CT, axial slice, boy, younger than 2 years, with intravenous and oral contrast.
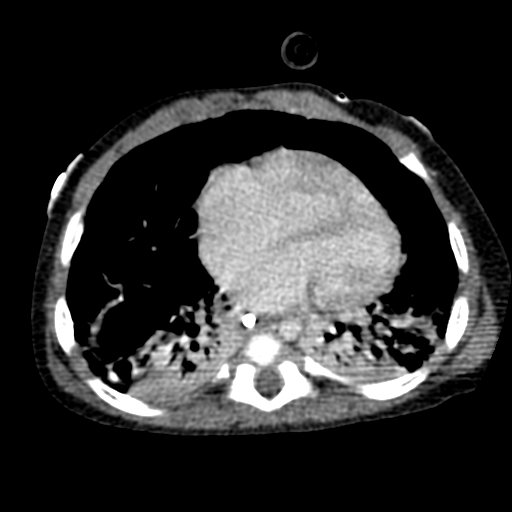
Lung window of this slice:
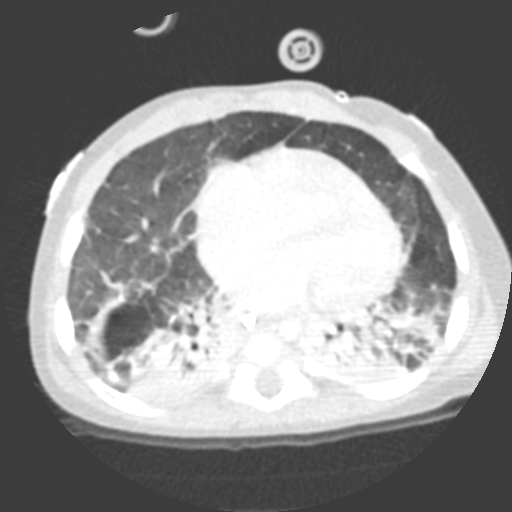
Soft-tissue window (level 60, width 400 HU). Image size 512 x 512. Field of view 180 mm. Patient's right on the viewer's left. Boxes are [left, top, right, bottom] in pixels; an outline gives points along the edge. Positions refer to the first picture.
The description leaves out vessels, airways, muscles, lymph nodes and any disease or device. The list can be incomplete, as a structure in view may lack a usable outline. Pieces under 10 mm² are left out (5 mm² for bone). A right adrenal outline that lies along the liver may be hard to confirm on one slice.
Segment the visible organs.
- Right lung: outline 241,110 278,112 281,115 281,140 269,149 239,161 224,163 209,172 192,204 196,224 189,237 195,242 197,258 211,285 203,295 190,304 181,305 171,316 171,322 179,320 182,323 181,330 157,328 128,357 129,369 122,374 114,361 104,361 97,352 107,309 103,309 89,324 89,334 81,342 76,337 76,322 67,298 72,259 85,230 92,198 112,167 138,146 176,128; area 32.6 cm²
- Heart: outline 278,150 313,152 337,162 359,180 394,223 400,246 397,264 388,283 370,299 330,313 281,314 232,295 207,269 198,248 197,222 208,186 225,169; area 32.4 cm²
- Esophagus: [236, 308, 269, 331]
- Vertebral canal: [255, 368, 281, 394]
- Left lung: outline 284,114 359,128 383,143 424,184 443,220 455,261 456,284 447,309 436,305 417,313 412,305 400,310 392,306 389,295 407,259 399,224 361,178 340,161 320,151 287,147 282,141; [437, 317, 445, 333]; area 14.2 cm²
- Bone: [54, 298, 74, 352]; [61, 212, 82, 264]; outline 95,379 99,380 109,388 121,394 126,394 139,400 151,409 159,410 161,413 157,415 138,415 113,406 100,397 88,382 89,380; [219, 366, 227, 376]; outline 285,360 294,363 298,371 309,383 310,391 307,394 294,398 278,408 269,411 262,410 249,403 236,401 229,396 232,382 236,375 236,368 240,364 247,363 256,369 253,377 254,389 263,398 269,401 273,399 284,385 284,379 278,366; [245, 334, 280, 365]; outline 306,356 309,356 315,362 330,370 334,374 347,378 348,381 342,381 323,374 313,374 307,371 304,365 304,358; outline 419,370 426,370 425,377 420,382 406,392 388,399 370,398 365,395 361,391 361,388 359,387 366,384 376,384 392,380 401,375 412,374; [401, 153, 426, 177]; [446, 298, 468, 348]; [449, 222, 467, 271]
- Body surface (skin): outline 281,82 317,84 352,98 380,102 410,116 431,133 471,186 499,236 510,265 507,300 499,333 475,386 469,392 439,405 407,415 315,431 259,435 150,433 104,425 68,410 50,394 38,373 32,349 30,301 48,207 60,191 70,168 114,125 165,96 203,88